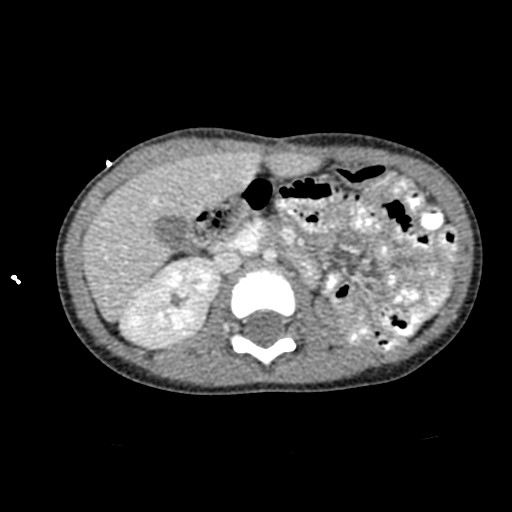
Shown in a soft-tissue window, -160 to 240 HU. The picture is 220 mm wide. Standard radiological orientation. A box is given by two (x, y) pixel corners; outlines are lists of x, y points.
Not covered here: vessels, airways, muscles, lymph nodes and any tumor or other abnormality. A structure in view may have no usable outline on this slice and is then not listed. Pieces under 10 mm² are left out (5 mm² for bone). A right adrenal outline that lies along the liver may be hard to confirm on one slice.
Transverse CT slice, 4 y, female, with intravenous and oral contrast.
On this slice:
Spinal canal at outline (259, 313) (275, 315) (279, 318) (281, 322) (282, 335) (273, 344) (267, 346) (260, 346) (253, 343) (246, 337) (245, 331) (248, 321) (251, 317). The liver is at outline (212, 152) (298, 153) (318, 157) (321, 163) (312, 171) (288, 177) (271, 173) (262, 163) (241, 192) (193, 217) (171, 211) (156, 214) (150, 221) (151, 232) (160, 245) (172, 253) (132, 292) (116, 320) (108, 321) (98, 308) (82, 262) (82, 239) (91, 219) (112, 192) (132, 176) (170, 160); 26.2 cm². The gallbladder is at outline (165, 214) (183, 216) (189, 224) (188, 240) (181, 247) (173, 249) (168, 248) (164, 246) (154, 234) (152, 229) (152, 222) (157, 217); 2.0 cm². Duodenum at outline (253, 215) (260, 217) (271, 225) (286, 243) (307, 250) (317, 258) (321, 271) (319, 281) (314, 287) (309, 285) (272, 247) (253, 255) (241, 255) (232, 249) (208, 251) (207, 248) (210, 244) (234, 233); 5.1 cm². The small intestine is at outline (390, 170) (413, 181) (426, 202) (440, 208) (455, 229) (457, 276) (447, 303) (412, 334) (406, 345) (388, 352) (372, 352) (343, 340) (333, 306) (320, 287) (331, 268) (351, 268) (377, 277) (380, 275) (377, 266) (368, 257) (354, 251) (318, 248) (281, 219) (275, 201) (279, 186) (294, 178) (330, 174) (346, 190) (357, 191) (381, 180); 38.4 cm². Large intestine: outline (260, 174) (268, 175) (275, 183) (275, 196) (271, 204) (265, 209) (249, 214) (234, 230) (212, 239) (205, 248) (193, 250) (191, 247) (191, 223) (194, 217) (208, 208) (240, 196); (313, 297)-(336, 330); outline (350, 163) (379, 163) (386, 165) (389, 169) (383, 176) (370, 183) (359, 187) (352, 187) (343, 181) (329, 167) (331, 165); 8.0 cm². Right kidney at outline (190, 257) (211, 261) (220, 281) (199, 329) (186, 339) (162, 348) (145, 347) (127, 339) (120, 330) (119, 319) (133, 295) (161, 269); 11.6 cm². Bones: outline (261, 270) (275, 272) (289, 284) (294, 300) (294, 309) (289, 315) (284, 315) (267, 308) (256, 309) (243, 317) (238, 317) (233, 312) (231, 307) (232, 290) (241, 278) (244, 278) (251, 272); outline (235, 336) (245, 338) (264, 349) (272, 346) (282, 338) (289, 337) (295, 344) (295, 347) (291, 351) (284, 351) (278, 354) (266, 363) (248, 352) (235, 351) (232, 344) (232, 339). The skin surface is at outline (192, 127) (219, 127) (270, 136) (317, 132) (365, 134) (404, 144) (438, 163) (465, 194) (477, 222) (482, 246) (477, 294) (465, 322) (452, 340) (424, 364) (397, 379) (319, 392) (179, 393) (136, 382) (105, 365) (75, 333) (60, 299) (55, 269) (60, 228) (78, 194) (113, 159) (147, 139).